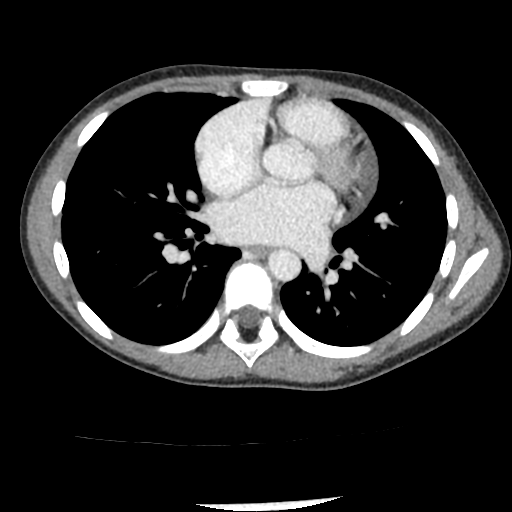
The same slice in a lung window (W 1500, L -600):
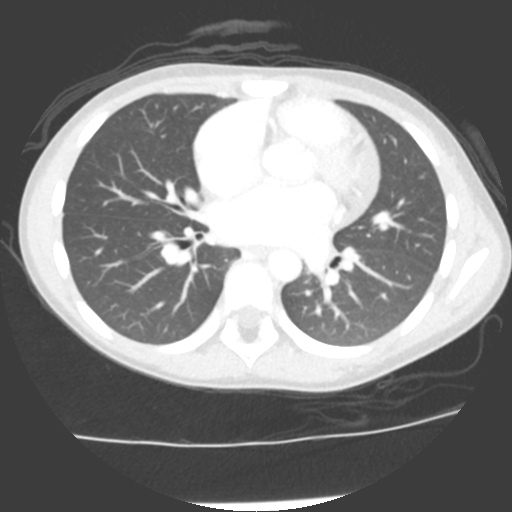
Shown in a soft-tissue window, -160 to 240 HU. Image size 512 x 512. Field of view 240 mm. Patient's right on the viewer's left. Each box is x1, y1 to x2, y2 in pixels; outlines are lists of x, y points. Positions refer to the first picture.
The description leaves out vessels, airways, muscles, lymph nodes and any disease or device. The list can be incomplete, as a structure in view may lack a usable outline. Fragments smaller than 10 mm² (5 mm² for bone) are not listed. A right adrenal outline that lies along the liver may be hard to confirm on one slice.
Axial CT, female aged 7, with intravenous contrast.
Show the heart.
Outline [278, 95, 331, 101, 360, 125, 377, 158, 377, 185, 370, 201, 355, 218, 335, 230, 324, 252, 314, 257, 304, 257, 293, 249, 276, 245, 225, 245, 217, 240, 202, 212, 205, 196, 194, 149, 200, 129, 214, 115, 233, 104].
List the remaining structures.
- Spinal canal: x1=236 y1=305 x2=260 y2=328
- Right lung: outline [149, 94, 212, 94, 232, 101, 211, 114, 195, 134, 193, 161, 199, 191, 186, 187, 183, 192, 185, 201, 191, 206, 180, 201, 172, 182, 168, 180, 165, 183, 167, 193, 163, 201, 179, 206, 180, 211, 173, 210, 177, 214, 202, 224, 205, 229, 198, 232, 188, 226, 180, 237, 167, 237, 163, 231, 151, 234, 161, 243, 160, 254, 167, 264, 189, 267, 176, 307, 186, 297, 188, 285, 198, 270, 193, 257, 201, 245, 239, 251, 239, 256, 225, 272, 223, 288, 211, 312, 194, 331, 170, 343, 143, 343, 117, 332, 106, 323, 78, 290, 62, 240, 66, 184, 82, 149, 117, 110] with a hole [155, 269, 158, 270, 156, 274, 134, 290, 131, 288]
- Left lung: outline [344, 100, 370, 106, 394, 120, 431, 163, 445, 200, 443, 250, 423, 296, 407, 316, 386, 333, 357, 345, 325, 343, 305, 333, 288, 316, 280, 296, 283, 286, 302, 272, 312, 274, 317, 277, 323, 302, 333, 310, 333, 316, 345, 319, 332, 302, 330, 288, 340, 281, 342, 271, 350, 272, 355, 265, 359, 266, 389, 286, 392, 284, 364, 265, 351, 245, 339, 251, 332, 241, 339, 230, 366, 211, 380, 181, 380, 160, 374, 142, 366, 128, 340, 105] with a hole [380, 211, 388, 211, 401, 227, 389, 226, 380, 230, 371, 221]
- Esophagus: x1=249 y1=245 x2=273 y2=260
- Skeleton: x1=51 y1=181 x2=64 y2=214; x1=53 y1=242 x2=68 y2=277; outline [78, 302, 82, 302, 85, 304, 100, 319, 110, 331, 110, 338, 104, 337, 99, 334, 82, 317, 78, 309]; x1=78 y1=112 x2=106 y2=145; outline [216, 310, 219, 316, 219, 323, 212, 334, 200, 344, 190, 350, 178, 353, 160, 350, 160, 348, 162, 347, 174, 344, 193, 335, 209, 321]; outline [266, 317, 269, 317, 273, 328, 277, 333, 277, 337, 273, 343, 254, 360, 250, 367, 220, 337, 226, 325, 226, 322, 230, 319, 234, 323, 237, 330, 238, 336, 236, 340, 238, 342, 243, 344, 257, 343, 261, 340, 259, 332]; x1=225 y1=263 x2=271 y2=312; x1=242 y1=80 x2=286 y2=96; outline [281, 311, 283, 311, 290, 322, 301, 332, 318, 342, 338, 347, 362, 346, 368, 347, 369, 350, 358, 356, 348, 358, 330, 358, 306, 351, 296, 343, 280, 324, 279, 314]; outline [429, 293, 432, 295, 432, 302, 428, 310, 412, 329, 407, 333, 402, 334, 401, 329, 405, 321]; outline [405, 123, 412, 124, 415, 126, 430, 141, 438, 158, 437, 164, 434, 163, 427, 155, 408, 130]; x1=440 y1=241 x2=455 y2=276; x1=446 y1=195 x2=458 y2=227; outline [485, 248, 488, 252, 479, 267, 459, 289, 454, 297, 451, 298, 449, 294, 458, 280, 466, 261, 474, 254]
- Outer skin contour: outline [185, 64, 348, 72, 387, 84, 423, 106, 454, 138, 510, 232, 510, 280, 492, 305, 470, 327, 439, 347, 372, 379, 329, 390, 185, 384, 134, 368, 90, 343, 48, 303, 28, 271, 20, 240, 20, 215, 26, 187, 49, 144, 89, 102, 140, 74]